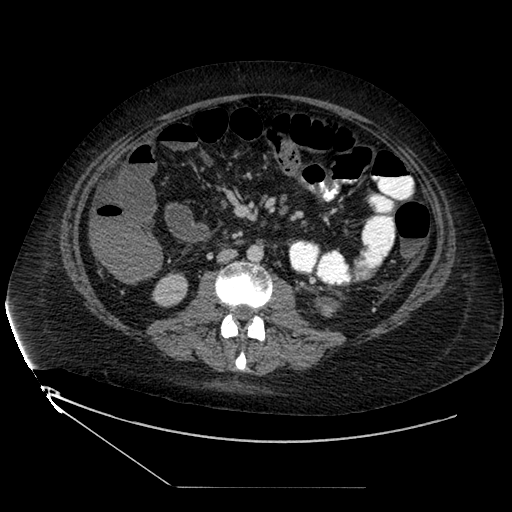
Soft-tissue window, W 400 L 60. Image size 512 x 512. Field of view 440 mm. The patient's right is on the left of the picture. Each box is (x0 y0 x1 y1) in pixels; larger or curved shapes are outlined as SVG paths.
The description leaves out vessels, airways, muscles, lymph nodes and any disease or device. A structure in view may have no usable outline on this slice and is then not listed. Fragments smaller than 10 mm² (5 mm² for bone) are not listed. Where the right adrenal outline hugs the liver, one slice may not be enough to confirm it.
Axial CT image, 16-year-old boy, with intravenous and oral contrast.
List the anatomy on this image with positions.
Large intestine: outline M111 172H115L117 176V194L122 206L157 240L163 253L159 270L148 279L135 284H124L114 278L96 259L90 244L89 218L92 198L98 185Z; (270 111 333 152); (394 200 431 260); 63.0 cm². Small intestine at outline M244 104L259 112L265 130H271L300 151L321 155L332 149L337 127L329 119L350 128L358 144L387 148L403 160L414 180L415 193L394 204L391 215L395 240L385 260L369 280L349 286L324 283L314 275L296 272L290 265L288 249L292 240L313 242L321 252L340 248L353 264L360 253L363 222L373 212L365 200L368 194L376 191L370 178L365 175L358 184L345 187L334 200L324 202L281 173L264 137L245 142L227 131L215 145L202 143L217 158V166L211 171L194 150L176 153L157 145V169L150 178L157 199L154 223L147 225L126 207L120 195L119 166L141 139L166 125L189 121L201 109L222 106L231 111Z; (163 198 210 244); 138.8 cm². The right kidney is at (152 273 187 306); 6.7 cm². The left kidney is at (320 303 332 316). Bones: (215 262 272 307); (221 314 238 338); (235 352 246 370); (247 316 265 341). The skin surface is at outline M238 60L305 62L346 72L398 100L433 135L475 205L501 279V326L493 350L480 369L442 389L380 409L337 417H281L175 403L105 385L67 371H35L28 365L8 319L6 291L30 223L61 166L110 111L146 86L189 68Z.